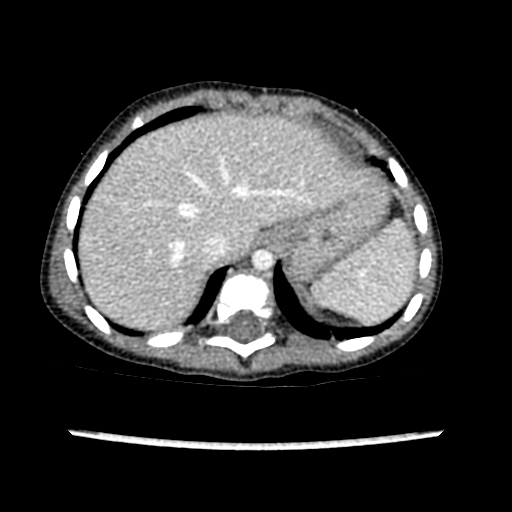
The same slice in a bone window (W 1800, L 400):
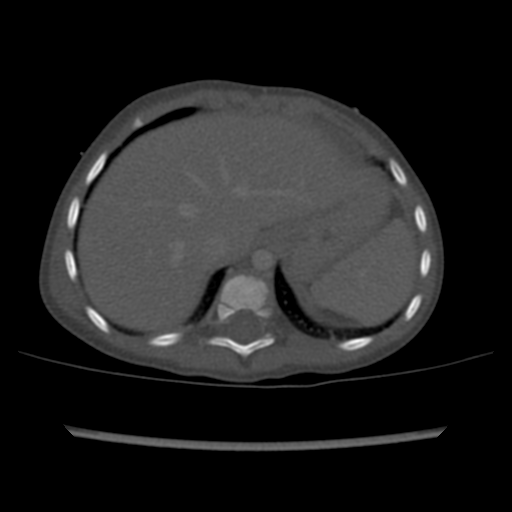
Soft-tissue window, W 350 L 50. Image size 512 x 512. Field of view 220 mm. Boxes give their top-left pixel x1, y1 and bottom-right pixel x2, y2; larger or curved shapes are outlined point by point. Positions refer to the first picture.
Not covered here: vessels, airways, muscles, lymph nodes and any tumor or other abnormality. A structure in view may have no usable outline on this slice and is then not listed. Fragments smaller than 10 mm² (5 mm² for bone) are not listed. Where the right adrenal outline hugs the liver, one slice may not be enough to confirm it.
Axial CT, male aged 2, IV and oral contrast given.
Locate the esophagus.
At x1=251 y1=232 x2=273 y2=246.
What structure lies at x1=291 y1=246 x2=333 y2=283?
Pancreas.
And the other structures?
- Spinal canal: x1=228 y1=315 x2=260 y2=342
- Right lung: outline [179, 108, 194, 108, 196, 110, 194, 113, 187, 117, 171, 121, 142, 133, 126, 144, 108, 162, 112, 154, 134, 132, 163, 114]; outline [220, 269, 224, 270, 224, 275, 210, 306, 203, 314, 196, 315, 196, 309, 202, 298, 210, 277]
- Left lung: outline [278, 269, 291, 289, 297, 304, 311, 322, 310, 324, 306, 323, 302, 319, 300, 319, 297, 322, 292, 321, 280, 307, 276, 298, 276, 291, 274, 285, 274, 278, 276, 271]
- Liver: outline [214, 114, 273, 115, 310, 126, 328, 139, 337, 156, 374, 174, 381, 181, 381, 193, 347, 195, 297, 217, 260, 227, 250, 236, 247, 252, 236, 261, 216, 267, 208, 276, 195, 306, 173, 325, 137, 328, 119, 323, 92, 300, 82, 277, 80, 233, 90, 200, 105, 174, 134, 141, 164, 126]
- Spleen: outline [397, 218, 408, 227, 417, 249, 415, 278, 407, 299, 387, 317, 372, 325, 365, 325, 316, 303, 310, 292, 312, 285, 332, 266]
- Stomach: outline [358, 195, 382, 198, 388, 202, 388, 210, 383, 226, 349, 253, 334, 256, 314, 245, 287, 241, 284, 225, 320, 212, 342, 199]
- Left adrenal gland: x1=297 y1=284 x2=312 y2=305
- Skeleton: x1=64 y1=249 x2=76 y2=281; x1=66 y1=196 x2=79 y2=229; x1=85 y1=151 x2=106 y2=184; x1=85 y1=306 x2=109 y2=333; x1=134 y1=118 x2=141 y2=127; x1=148 y1=331 x2=181 y2=347; outline [266, 334, 271, 335, 274, 339, 273, 342, 265, 347, 256, 349, 245, 356, 234, 351, 229, 347, 212, 345, 207, 343, 207, 341, 211, 338, 220, 336, 228, 337, 240, 344, 247, 344, 263, 337]; x1=218 y1=276 x2=270 y2=322; x1=338 y1=337 x2=373 y2=351; x1=389 y1=158 x2=407 y2=186; x1=404 y1=294 x2=422 y2=321; x1=414 y1=204 x2=427 y2=233; x1=419 y1=249 x2=431 y2=277
- Outer skin contour: outline [199, 81, 227, 81, 312, 92, 357, 111, 392, 142, 428, 196, 442, 246, 442, 276, 437, 298, 424, 323, 404, 344, 385, 357, 350, 371, 237, 382, 181, 375, 123, 361, 85, 342, 52, 314, 40, 285, 42, 255, 58, 201, 82, 157, 104, 129, 135, 101, 165, 88]